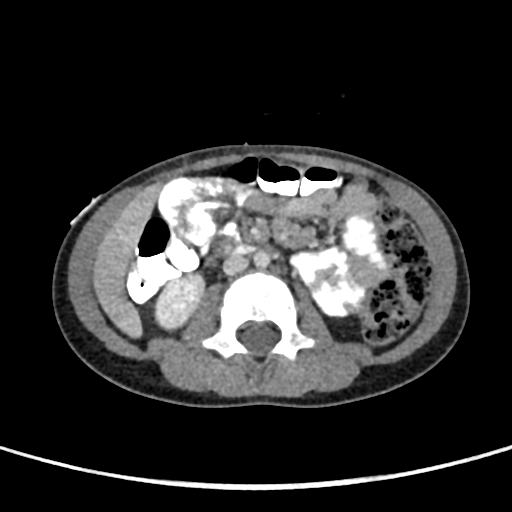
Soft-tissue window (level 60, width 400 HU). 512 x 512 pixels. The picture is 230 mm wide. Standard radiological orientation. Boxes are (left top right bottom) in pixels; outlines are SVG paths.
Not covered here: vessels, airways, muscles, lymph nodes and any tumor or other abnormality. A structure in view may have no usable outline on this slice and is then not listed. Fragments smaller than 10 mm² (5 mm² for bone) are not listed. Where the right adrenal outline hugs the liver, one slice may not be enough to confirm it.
Axial CT image, male aged 2, with contrast.
Anatomy:
[{"structure": "liver", "location": ["outline M159 182L162 183L161 189L135 239L125 270L124 295L136 310L141 327L140 335L133 337L115 323L98 299L93 282L94 261L101 240L123 209L143 189Z"], "area": "9.0 cm²"},
{"structure": "duodenum", "location": ["(230 244 273 255)"]},
{"structure": "small intestine", "location": ["outline M183 176L226 178L265 194L290 198L306 197L326 188H334L339 196L351 179L361 176L367 180L368 190L376 197L373 226L378 249L390 274L370 286L354 314L328 315L317 306L289 258L295 251H318L338 246L339 222L326 216L287 218L252 209H244L239 214L237 226L242 242L216 265L207 266L199 252L207 239L197 232L189 239L185 238L157 206L165 184Z"], "area": "29.7 cm²"},
{"structure": "large intestine", "location": ["outline M155 215L163 217L194 250L198 264L195 269L185 271L169 280L145 302L138 303L128 291V264L146 222Z", "(190 234 205 245)", "outline M248 156L268 157L297 168L310 165L327 166L336 169L341 174L343 182L338 187H323L307 195L292 196L267 193L254 185L241 183L227 175L226 169L231 164Z", "outline M381 194L393 200L416 227L429 248L433 276L427 299L415 321L396 339L383 345H373L364 336L359 312L371 288L391 275V268L379 246L374 219Z"], "area": "27.8 cm²"},
{"structure": "right kidney", "location": ["(155 275 204 329)"], "area": "3.9 cm²"},
{"structure": "bones", "location": ["outline M257 272L271 275L285 284L293 300L296 327L303 336L314 342L310 347H300L293 359L272 351L280 341L282 331L269 319H248L235 329V338L245 348V353H234L225 357L216 349L206 347L202 343L221 328V309L230 286L241 277Z"]},
{"structure": "skin surface", "location": ["outline M225 145H300L344 152L392 170L424 190L452 223L463 248L469 276L467 316L457 340L446 355L427 372L397 389L368 399L322 408L273 405L196 408L175 405L126 390L84 363L60 329L52 297L54 267L70 225L95 197L134 173L179 154Z"]}]